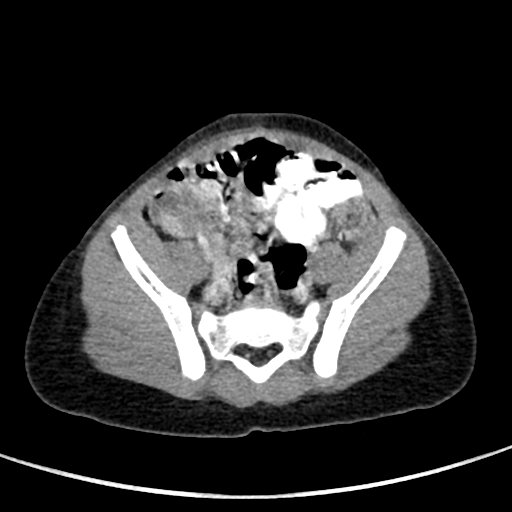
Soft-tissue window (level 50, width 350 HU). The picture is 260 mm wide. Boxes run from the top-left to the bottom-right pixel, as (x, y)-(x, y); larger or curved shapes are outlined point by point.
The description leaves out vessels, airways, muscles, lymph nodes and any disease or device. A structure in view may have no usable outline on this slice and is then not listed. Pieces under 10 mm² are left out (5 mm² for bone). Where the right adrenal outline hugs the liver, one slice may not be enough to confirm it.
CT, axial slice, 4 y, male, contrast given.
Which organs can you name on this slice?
Large intestine and small intestine.
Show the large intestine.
At (147, 184)-(187, 223); (271, 241)-(309, 295); (328, 194)-(375, 242).
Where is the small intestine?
Outline (256, 134) (264, 134) (301, 152) (343, 162) (356, 172) (364, 190) (327, 209) (327, 220) (334, 237) (313, 246) (302, 240) (290, 239) (275, 245) (269, 256) (273, 288) (271, 299) (215, 307) (206, 304) (200, 295) (212, 272) (212, 251) (208, 239) (200, 233) (188, 238) (171, 237) (160, 226) (164, 216) (180, 213) (189, 200) (182, 184) (165, 182) (162, 178) (181, 159) (198, 161).
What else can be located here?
- Bones: outline (119, 225) (125, 228) (132, 245) (157, 278) (168, 289) (185, 299) (191, 312) (191, 325) (204, 358) (204, 370) (198, 378) (192, 379) (183, 373) (174, 337) (161, 310) (124, 265) (111, 236); outline (315, 302) (319, 306) (315, 316) (317, 329) (307, 348) (299, 357) (286, 360) (262, 382) (254, 381) (230, 359) (213, 356) (198, 330) (204, 312) (223, 318) (246, 308) (269, 308) (297, 320) with a hole (241, 341) (256, 346) (279, 341) (284, 349) (264, 366) (255, 367) (228, 352) (234, 342); outline (392, 226) (405, 234) (401, 249) (382, 280) (353, 315) (339, 347) (335, 372) (327, 377) (322, 377) (314, 368) (313, 357) (332, 303) (351, 291) (365, 275) (384, 243) (386, 231)
- Skin surface: outline (243, 111) (297, 112) (334, 127) (378, 166) (443, 251) (467, 294) (477, 333) (473, 371) (455, 395) (427, 409) (362, 423) (288, 433) (197, 439) (162, 437) (104, 425) (55, 409) (35, 393) (24, 367) (24, 342) (36, 303) (58, 263) (114, 197) (176, 139) (206, 120)